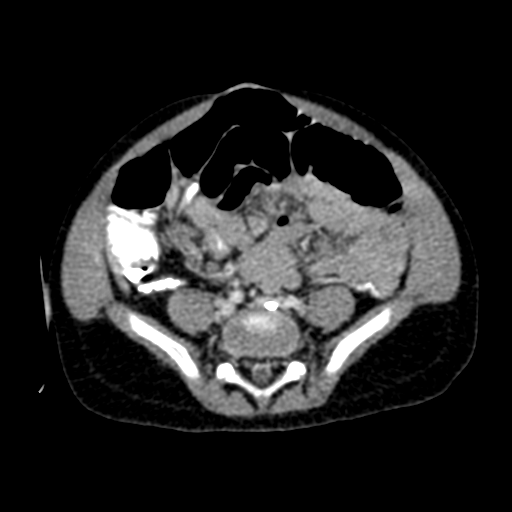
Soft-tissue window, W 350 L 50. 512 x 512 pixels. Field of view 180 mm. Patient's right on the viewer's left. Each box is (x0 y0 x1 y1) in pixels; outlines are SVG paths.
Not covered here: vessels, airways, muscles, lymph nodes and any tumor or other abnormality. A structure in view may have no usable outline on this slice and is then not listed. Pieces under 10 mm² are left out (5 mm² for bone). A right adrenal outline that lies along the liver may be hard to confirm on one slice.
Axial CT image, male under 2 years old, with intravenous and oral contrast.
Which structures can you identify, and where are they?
Liver: outline M106 241L112 257L127 283L129 288L128 294L122 289L112 271L105 250Z. Large bowel: outline M219 96L224 97L227 105L231 121L229 128L201 173L173 185L153 223L159 254L156 272L180 276L187 283L181 287L145 293L126 276L108 240L107 210L115 172L130 158L195 120Z; outline M332 276L342 277L354 282H370L377 290L388 292L389 295L383 298L375 297L368 291L353 289L342 283L308 284V282L311 279Z. Small bowel at outline M248 86L280 93L311 117L371 144L389 158L405 191L410 223L407 260L395 289H381L369 279L355 280L338 274L309 276L300 268L298 271L302 279L297 289L267 294L240 274L236 265L240 252L235 247L220 260L205 254L184 253L168 239L162 214L174 187L201 176L220 141L233 125L226 94L235 88Z. Bone at outline M131 315L135 316L182 346L194 364L197 370V375L193 377L187 375L177 362L164 349L135 331L132 328L130 322Z; outline M294 361L301 363L305 371L298 378L282 383L269 394L261 393L256 395L240 383L235 381H228L223 377L219 378L217 376L218 367L221 364L228 363L231 365L236 375L244 383L256 390L263 392L280 381L285 375L290 363Z; outline M386 309L389 311L387 322L381 328L360 342L346 356L337 369L334 371H328L327 367L339 343L349 334L363 326Z. The body surface (skin) is at outline M251 80H262L279 89L311 90L342 100L387 126L427 164L457 207L477 260L479 313L473 354L449 388L428 401L306 429L192 433L124 423L98 415L83 406L68 385L54 330L47 320L43 296L42 283L68 205L99 157L143 118L181 98L218 94Z.